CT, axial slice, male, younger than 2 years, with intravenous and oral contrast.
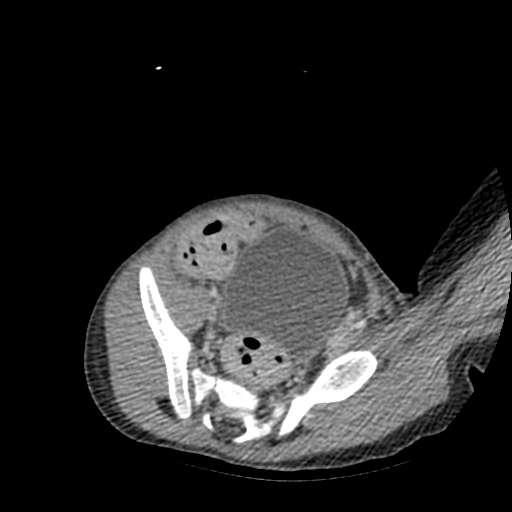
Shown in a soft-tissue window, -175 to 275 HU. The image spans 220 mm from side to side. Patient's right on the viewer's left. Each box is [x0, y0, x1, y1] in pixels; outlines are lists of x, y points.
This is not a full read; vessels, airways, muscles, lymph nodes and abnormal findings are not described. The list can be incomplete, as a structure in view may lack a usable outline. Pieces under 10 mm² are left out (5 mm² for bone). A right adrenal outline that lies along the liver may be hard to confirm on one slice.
Structures:
| Organ or tissue | Where |
|---|---|
| Large intestine | outline 227,211 249,211 259,214 266,219 266,227 256,240 242,245 223,281 200,282 182,275 173,261 173,248 179,235 190,224; 8.4 cm² |
| Urinary bladder | outline 280,227 298,230 327,247 341,263 347,285 347,300 341,317 317,346 302,356 297,356 273,335 255,330 225,331 222,327 226,286 242,250; 21.2 cm² |
| Rectum | outline 238,333 265,335 283,345 293,361 289,375 262,389 248,387 233,378 222,363 219,348 223,336; 6.0 cm² |
| Bones | outline 144,267 150,269 170,319 190,344 186,362 190,412 184,418 180,417 170,398 164,357 142,306 139,276; outline 195,369 198,369 207,376 211,376 215,379 230,381 244,388 257,400 254,407 252,409 229,407 221,401 219,394 213,387 207,391 198,403 196,402 196,384 192,375 192,372; [235, 412, 272, 442]; outline 356,351 369,351 375,358 377,363 373,373 346,398 333,402 315,403 290,431 280,434 280,429 294,398 305,394 333,360 |
| Skin surface | outline 490,174 497,177 503,193 511,242 511,269 503,318 488,358 474,363 467,372 467,398 438,431 418,437 388,455 359,457 333,467 281,470 232,463 134,439 117,429 100,410 88,385 84,365 86,337 94,307 113,274 150,239 185,213 208,202 244,195 272,196 308,206 349,229 396,287 414,296 422,287 419,278 422,266 449,224 |